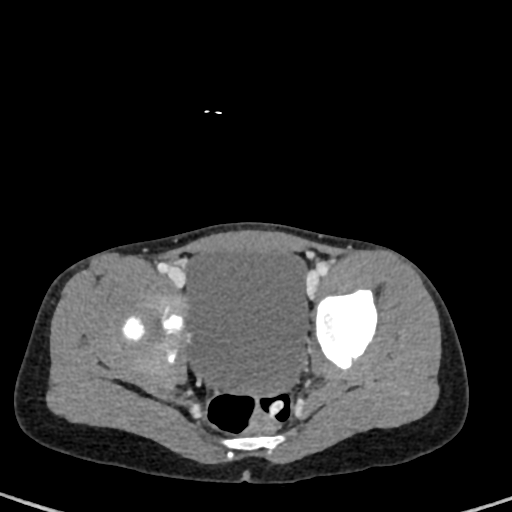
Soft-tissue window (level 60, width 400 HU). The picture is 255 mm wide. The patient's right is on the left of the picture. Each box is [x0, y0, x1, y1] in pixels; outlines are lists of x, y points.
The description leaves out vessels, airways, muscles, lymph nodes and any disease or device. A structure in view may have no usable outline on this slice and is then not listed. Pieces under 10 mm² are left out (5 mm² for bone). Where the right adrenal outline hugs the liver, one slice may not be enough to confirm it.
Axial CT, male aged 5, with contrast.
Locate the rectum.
Outline 219,392 288,393 292,401 290,417 278,431 271,434 241,437 228,435 212,427 206,419 206,404 211,396.
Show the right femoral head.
At [122, 317, 145, 341].
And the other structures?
Urinary bladder: outline 203,252 285,252 299,257 305,264 305,352 301,371 288,389 279,392 225,390 210,385 195,369 189,346 187,264
Other bones: [163, 315, 182, 333]; [168, 353, 175, 362]; [224, 436, 283, 449]; outline 359,289 369,290 372,294 376,311 375,329 363,352 356,358 352,358 350,366 343,369 325,355 318,341 317,308 320,302 328,296 346,295
Outer skin contour: outline 231,222 282,224 366,241 401,254 419,268 435,287 449,312 465,362 468,407 463,424 454,437 435,451 407,463 284,486 209,485 157,479 126,469 76,461 34,442 16,418 14,388 36,314 53,281 76,262 109,248